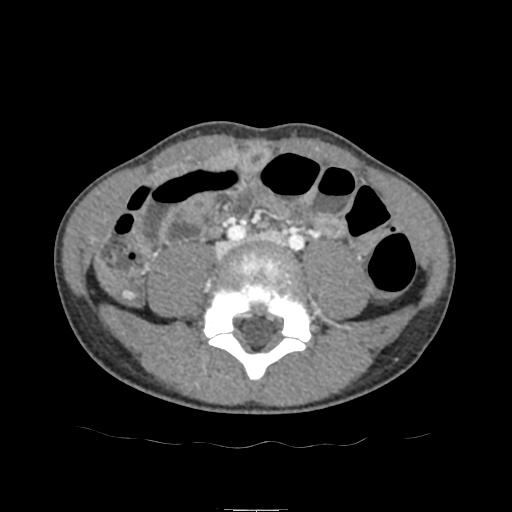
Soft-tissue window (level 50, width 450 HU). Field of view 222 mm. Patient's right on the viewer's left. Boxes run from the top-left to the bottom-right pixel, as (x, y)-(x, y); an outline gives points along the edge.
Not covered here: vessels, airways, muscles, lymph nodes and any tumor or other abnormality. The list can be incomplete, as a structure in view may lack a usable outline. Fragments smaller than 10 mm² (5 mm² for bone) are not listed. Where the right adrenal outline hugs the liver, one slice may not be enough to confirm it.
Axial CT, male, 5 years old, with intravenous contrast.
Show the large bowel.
Outline (142, 183) (152, 185) (151, 195) (143, 210) (143, 222) (153, 250) (140, 273) (145, 290) (145, 304) (142, 307) (131, 307) (119, 302) (105, 290) (96, 274) (94, 259) (124, 202) (133, 189); outline (362, 181) (369, 184) (386, 202) (409, 239) (416, 258) (416, 272) (410, 285) (395, 300) (384, 304) (376, 304) (371, 299) (366, 261) (349, 242) (344, 221) (344, 213).
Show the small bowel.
Outline (252, 147) (302, 152) (353, 171) (355, 187) (341, 215) (343, 238) (327, 237) (298, 220) (257, 207) (246, 219) (226, 217) (221, 222) (223, 233) (217, 239) (201, 238) (161, 247) (154, 243) (145, 223) (146, 208) (154, 187) (149, 180) (153, 171) (210, 158) (229, 150) with a hole (219, 194) (232, 200) (232, 206) (226, 211) (213, 208).
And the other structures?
Bone: outline (246, 284) (259, 284) (272, 288) (280, 295) (289, 296) (303, 307) (309, 318) (310, 336) (303, 349) (287, 353) (271, 363) (257, 379) (248, 375) (236, 357) (212, 345) (204, 332) (206, 312) (214, 296) (223, 290) (238, 291) with a hole (258, 301) (283, 320) (284, 338) (269, 352) (249, 354) (231, 333) (232, 319); (242, 259)-(276, 275)
Body surface (skin): outline (213, 121) (254, 126) (302, 123) (330, 130) (411, 180) (439, 209) (454, 249) (452, 290) (435, 335) (417, 360) (399, 376) (359, 397) (321, 409) (286, 414) (224, 413) (187, 407) (138, 390) (102, 368) (81, 345) (62, 306) (54, 267) (56, 237) (65, 213) (86, 187) (112, 168) (175, 132)